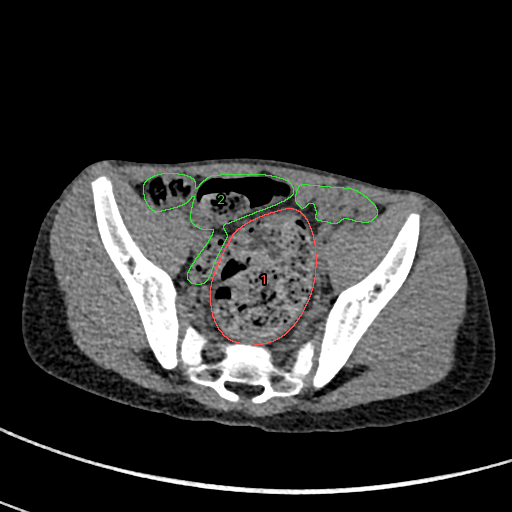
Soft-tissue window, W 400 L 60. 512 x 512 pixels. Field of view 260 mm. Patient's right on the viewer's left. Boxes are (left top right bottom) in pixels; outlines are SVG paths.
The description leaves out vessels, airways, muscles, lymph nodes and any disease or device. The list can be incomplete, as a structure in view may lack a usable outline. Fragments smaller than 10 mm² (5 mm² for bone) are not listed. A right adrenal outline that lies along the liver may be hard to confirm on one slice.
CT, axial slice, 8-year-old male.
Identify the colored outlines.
1: rectum
2: large intestine
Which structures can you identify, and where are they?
- Large intestine: outline M161 173L190 176L196 188L211 175L265 174L289 181L293 194L275 205L226 223L223 227L227 237L208 279L195 284L187 279V272L213 230L201 229L191 222L193 196L186 203L170 209L154 211L149 208L144 199L143 184L148 178Z; (295 184 377 223)
- Rectum: outline M285 208L300 211L313 234L316 267L311 294L297 321L281 337L262 344L232 341L222 334L212 316L210 286L214 271L238 228L259 216Z
- Bones: outline M102 176L111 184L119 214L131 239L146 259L169 276L173 285L178 329L175 349L177 361L171 368L161 364L150 346L127 284L101 239L92 182Z; outline M188 328L204 340L199 350L201 365L222 362L228 356L226 348L238 344L262 348L268 353L269 362L274 368L291 373L299 352L309 343L313 352L311 366L305 374L298 376L302 385L296 393L275 395L258 403L252 400L264 392L263 385L247 380H225V389L238 397L232 401L222 397L211 386L197 383L190 378L187 373L189 365L181 354Z; outline M411 214L418 215L419 230L414 256L405 279L361 335L344 364L327 382L317 387L313 379L319 365L326 323L334 304L344 290L359 283L379 265Z
- Skin surface: outline M222 158L292 162L372 184L409 190L433 201L466 243L484 283L495 343L493 372L485 389L459 409L420 421L342 432L277 433L181 420L129 407L68 385L38 367L26 350L22 335L24 286L40 226L68 183L87 166L103 160L178 163Z